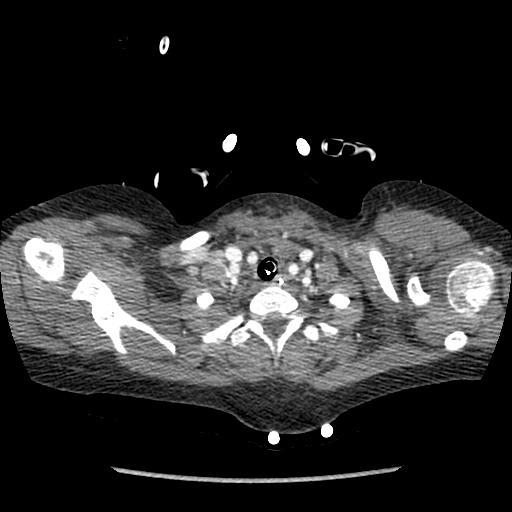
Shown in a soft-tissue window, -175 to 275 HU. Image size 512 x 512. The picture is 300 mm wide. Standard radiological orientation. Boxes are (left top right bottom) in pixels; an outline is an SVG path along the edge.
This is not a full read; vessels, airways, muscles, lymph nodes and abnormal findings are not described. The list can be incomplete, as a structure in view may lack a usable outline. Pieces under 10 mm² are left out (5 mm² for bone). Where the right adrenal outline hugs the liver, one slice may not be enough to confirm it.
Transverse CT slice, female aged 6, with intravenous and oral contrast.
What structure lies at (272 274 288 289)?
Esophagus.
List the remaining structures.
- Spinal canal: (263 315 285 332)
- Bones: (24 238 64 281); outline M88 272H92L109 288L116 303L123 311L136 321L149 326L160 337L172 343L175 348L174 352L150 333L127 324L119 327V338L125 352L118 351L112 339L94 320L91 304L85 299L72 298V293Z; (182 232 207 250); (197 291 213 308); outline M239 316L241 317L242 321L223 340L219 342L208 343L204 340V336L207 333L213 331Z; outline M250 320H255L261 326L262 333L268 339L270 344L250 328L245 330L248 336L241 344L234 345L232 343V334L239 328L243 327Z; outline M274 286L286 291L296 301L297 306L292 311L296 315L303 317L299 326L285 341L280 351L278 350V339L286 330V327L291 320L289 316L292 312L289 311L283 315L279 311H269L265 315H259L253 312L250 308L251 301L259 292L266 288Z; (304 326 317 340); (321 323 335 334); (330 293 349 308); outline M373 251L379 252L387 264L390 281L397 297L396 300L392 299L383 290L376 277L370 259V253Z; outline M414 277L418 279L420 287L429 297L428 301L424 304H416L408 294V282Z; (444 331 466 350); (447 262 493 314)
- Skin surface: outline M394 180L435 186L510 231V299L493 350L476 377L390 393L349 408L330 424L322 425L320 430L318 427L297 434H278L274 430L269 433L256 430L209 407L55 389L38 382L28 371L1 299V223L13 214L79 188L122 184L150 193L183 222L198 220L237 198L265 192L298 196L334 214L348 216L358 209L371 189Z